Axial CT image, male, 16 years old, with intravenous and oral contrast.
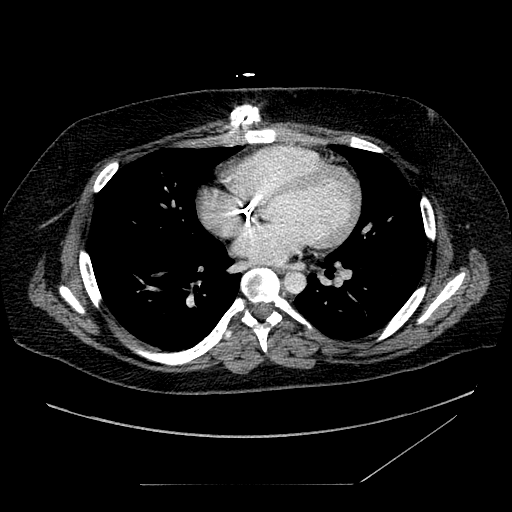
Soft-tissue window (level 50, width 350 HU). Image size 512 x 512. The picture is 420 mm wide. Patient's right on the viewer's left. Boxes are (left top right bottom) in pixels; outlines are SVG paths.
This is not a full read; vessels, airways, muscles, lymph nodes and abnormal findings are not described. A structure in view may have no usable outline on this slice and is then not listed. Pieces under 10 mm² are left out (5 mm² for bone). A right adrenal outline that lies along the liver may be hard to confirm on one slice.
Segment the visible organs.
[{"structure": "spinal canal", "location": ["(254 303 270 319)"]},
{"structure": "right lung", "location": ["outline M235 146L237 151L214 166L199 184L193 201L198 221L224 246L232 260L225 271L240 275L237 293L212 329L195 344L172 351L152 345L119 322L98 287L88 251L96 197L122 167L156 150Z with a hole M172 199L176 202L173 209L170 207Z with a hole M200 265L204 267L202 272L197 271Z with a hole M158 271L165 273L159 277L154 276Z with a hole M197 279L202 283L194 288L196 305L188 308L185 305L187 293L183 288Z with a hole M145 283L155 285L161 290L159 292L144 290Z"]},
{"structure": "left lung", "location": ["outline M336 146L366 150L388 159L419 202L425 235L423 269L411 294L384 324L353 339L330 337L323 333L294 303L308 285L310 275H314L323 286L335 288H340L353 275V270L339 260L331 264L334 268L331 277L322 265L326 257L346 241L362 213L360 179L346 157L334 148Z with a hole M369 221L374 224L364 239L359 232Z with a hole M347 292H349L358 301H353L347 295Z"]},
{"structure": "heart", "location": ["outline M270 143L311 145L333 150L346 160L359 179V217L343 240L321 257L304 261L232 260L224 244L205 229L198 217L195 196L201 181L238 150Z"]},
{"structure": "esophagus", "location": ["(276 265 286 276)"]},
{"structure": "bones", "location": ["outline M62 287H65L69 290L83 311H78L62 295L60 292V289Z", "outline M82 253L86 254L89 258L93 276L99 291V297L96 303H94L90 298L84 285L80 271V255Z", "outline M113 163L117 165L115 172L100 189L95 190L94 185L96 179L107 166Z", "outline M238 299L241 300L243 303L242 309L231 316L227 323L225 331L219 340L201 355L189 361L177 364L164 363L147 357L145 355L171 354L182 352L194 347L212 332L225 313Z", "outline M254 268H267L274 273L279 282L277 294L288 304L291 310L304 320V322H301L294 318L272 300H255V298L261 290L260 287L262 284V277L259 274L251 276L245 283L244 286L246 291L244 292L242 290V279L244 275Z", "(242 313 256 325)", "(247 130 274 142)", "(255 327 267 350)", "(267 312 281 324)", "outline M353 138H357L368 142L379 150L378 151L356 147L352 145Z", "outline M421 288L424 290V293L413 312L396 330L386 337L382 338V334L395 315L409 300L411 296Z", "(420 199 435 237)", "outline M461 274H463V278L455 291L449 297L441 302L426 319L420 321V318L448 283Z"]},
{"structure": "skin surface", "location": ["outline M296 86L357 88L411 98L444 118L473 152L499 191L510 220V289L499 332L489 347L420 369L356 383L251 393L173 395L140 391L103 381L18 343L1 290L2 216L18 185L61 132L87 116L170 94L215 88Z"]}]